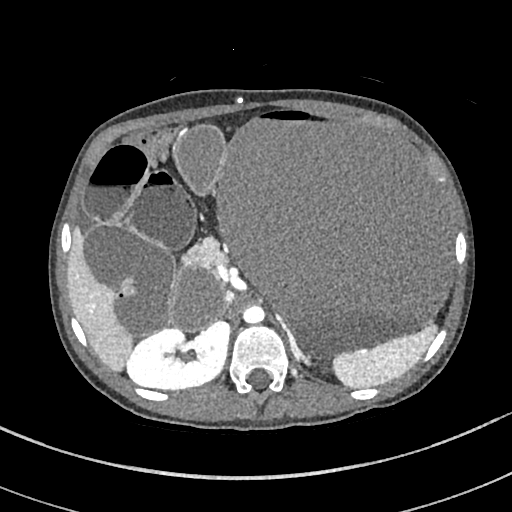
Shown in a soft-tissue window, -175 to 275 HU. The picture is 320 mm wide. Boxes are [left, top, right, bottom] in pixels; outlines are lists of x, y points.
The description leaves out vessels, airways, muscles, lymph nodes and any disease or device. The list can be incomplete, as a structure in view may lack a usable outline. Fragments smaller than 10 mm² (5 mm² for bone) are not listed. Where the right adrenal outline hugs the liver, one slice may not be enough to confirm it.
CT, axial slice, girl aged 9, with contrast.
Anatomy:
| Organ or tissue | Where |
|---|---|
| Liver | outline 76,227 79,228 82,236 85,265 97,281 113,291 111,303 113,312 131,338 131,348 120,370 112,369 98,356 72,306 68,288 68,264 72,235; 16.2 cm² |
| Small intestine | outline 115,145 129,145 142,151 150,171 158,168 167,170 191,197 196,208 193,237 175,254 176,267 168,304 171,325 139,339 133,336 116,313 114,289 93,274 85,254 85,236 90,225 82,205 84,185 101,157; 58.3 cm² |
| Large intestine | outline 178,124 180,125 180,128 173,139 166,160 161,165 156,167 153,167 151,165 148,155 139,146 124,143 121,140 121,137 127,134; 5.1 cm² |
| Right kidney | outline 219,321 229,325 227,351 221,370 208,382 187,388 164,389 142,386 129,376 128,361 134,348 143,340 162,330 178,330 185,340 175,347 174,352 165,351 163,356 168,360 187,364 197,359 195,350 198,342 204,333; 17.6 cm² |
| Duodenum | outline 188,262 205,266 215,274 223,290 225,301 221,316 212,324 196,331 184,331 176,327 172,322 170,313 174,285 180,270; outline 201,125 214,126 225,141 219,173 210,190 203,196 197,195 190,188 174,159 174,149 182,134 191,128; 22.2 cm² |
| Pancreas | [181, 236, 228, 267]; 3.7 cm² |
| Stomach | outline 282,109 322,112 387,130 407,140 422,158 443,199 454,240 454,271 450,287 439,309 422,326 369,347 313,353 300,345 283,315 241,270 222,235 218,217 218,191 228,144 255,116; 173.2 cm² |
| Spinal canal | [249, 369, 268, 388] |
| Left adrenal gland | outline 276,313 284,321 298,347 309,361 309,365 297,359 293,354 290,347 288,335 277,320 275,315; 1.5 cm² |
| Spleen | outline 432,324 438,326 434,338 414,364 401,375 383,383 363,388 352,387 337,377 333,368 333,360 338,355 364,353 392,340 413,334; 13.1 cm² |
| Bones | [61, 224, 71, 251]; [71, 318, 86, 345]; [136, 388, 167, 400]; outline 252,326 266,327 272,330 281,340 287,359 287,368 279,391 270,388 269,386 274,380 273,374 262,366 252,368 245,375 245,382 251,386 249,391 240,393 232,379 230,366 235,342 241,332; [351, 389, 377, 399]; [425, 331, 445, 360]; [455, 233, 466, 262] |
| Skin surface | outline 219,88 312,88 380,100 415,120 449,160 471,218 475,255 473,290 465,325 451,357 415,395 394,405 325,425 267,432 198,429 150,421 130,413 100,392 70,359 52,312 48,250 56,212 82,146 100,125 126,110 181,92 |